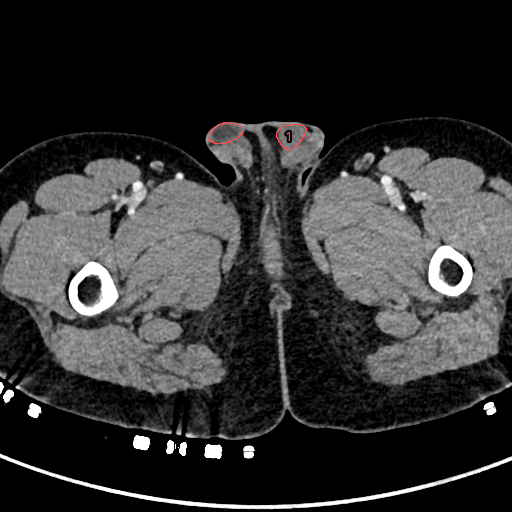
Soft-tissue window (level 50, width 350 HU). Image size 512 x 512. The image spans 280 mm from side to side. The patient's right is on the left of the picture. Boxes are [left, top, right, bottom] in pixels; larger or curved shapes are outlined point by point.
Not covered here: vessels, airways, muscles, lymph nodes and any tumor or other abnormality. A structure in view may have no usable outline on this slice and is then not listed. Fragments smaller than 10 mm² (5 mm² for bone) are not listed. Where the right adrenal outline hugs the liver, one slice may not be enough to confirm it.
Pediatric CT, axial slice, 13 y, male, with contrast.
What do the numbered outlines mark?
1: gonads (testes)
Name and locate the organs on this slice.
- Gonads (testes): [208, 122, 243, 143]; [276, 124, 306, 149]; 3.5 cm²
- Bones: [68, 261, 117, 315]; [428, 245, 472, 295]
- Skin surface: outline 420,116 466,120 511,141 510,387 486,395 452,416 377,432 317,429 287,414 268,433 246,443 217,436 197,437 183,432 128,428 89,419 29,397 13,383 1,381 1,164 39,142 76,132 140,134 163,140 207,160 208,136 214,127 225,122 301,122 336,140 372,124